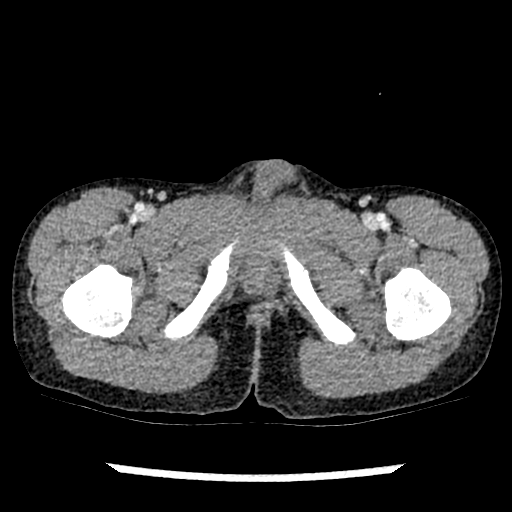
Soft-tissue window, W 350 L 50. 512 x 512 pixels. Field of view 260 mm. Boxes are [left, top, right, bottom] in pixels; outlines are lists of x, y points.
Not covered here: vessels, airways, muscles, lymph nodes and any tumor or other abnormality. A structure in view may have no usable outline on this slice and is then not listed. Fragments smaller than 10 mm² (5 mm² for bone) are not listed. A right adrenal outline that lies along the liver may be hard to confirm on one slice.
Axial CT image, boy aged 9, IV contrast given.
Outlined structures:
Right proximal femur: outline 103,265 131,281 129,320 119,333 112,336 97,335 81,329 63,307 67,289
Left proximal femur: outline 406,268 418,270 442,291 449,301 449,314 446,319 430,333 415,339 397,338 390,332 386,324 386,284
Other bones: outline 230,245 231,251 228,258 228,268 226,270 227,278 220,292 211,301 197,325 189,333 176,338 168,337 165,332 167,325 193,301 206,279 211,261; outline 285,251 288,251 307,271 313,290 322,304 354,333 354,336 350,341 337,344 324,335 317,322 291,285 287,263 285,261
Skin surface: outline 270,159 298,164 348,187 401,185 429,190 463,205 483,223 499,256 501,303 487,357 468,382 444,397 403,409 356,417 300,420 252,402 223,413 202,416 127,412 50,389 32,376 14,336 12,278 22,236 44,205 67,190 97,180 149,178 203,182 245,162